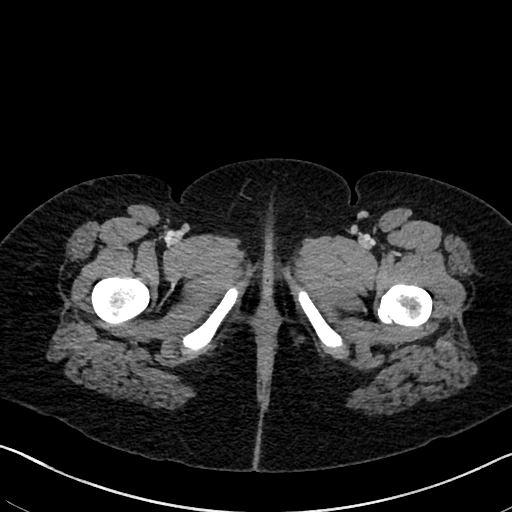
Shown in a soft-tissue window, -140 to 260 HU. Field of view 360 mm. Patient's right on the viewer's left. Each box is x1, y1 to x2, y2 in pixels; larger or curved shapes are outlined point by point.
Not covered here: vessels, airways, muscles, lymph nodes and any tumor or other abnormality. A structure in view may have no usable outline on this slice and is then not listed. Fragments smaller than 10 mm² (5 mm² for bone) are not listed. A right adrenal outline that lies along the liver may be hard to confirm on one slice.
Transverse CT slice, female, 9 years old, contrast given.
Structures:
| Label | Position |
|---|---|
| Rectum | x1=262 y1=304 x2=271 y2=319 |
| Upper right femur | x1=91 y1=277 x2=149 y2=323 |
| Upper left femur | x1=377 y1=284 x2=432 y2=326 |
| Remaining bones | outline [231, 288, 234, 288, 237, 292, 235, 301, 218, 324, 210, 340, 205, 345, 196, 350, 187, 347, 183, 342, 184, 338, 188, 334, 196, 330, 207, 320, 220, 304, 228, 290]; outline [300, 292, 305, 292, 307, 294, 324, 321, 340, 337, 340, 345, 334, 347, 328, 346, 321, 340, 300, 303] |
| Body surface (skin) | outline [262, 158, 312, 162, 350, 182, 384, 170, 418, 174, 460, 188, 510, 219, 510, 411, 463, 433, 438, 439, 416, 451, 390, 459, 330, 471, 268, 475, 204, 471, 116, 451, 90, 440, 61, 421, 0, 398, 2, 237, 45, 201, 88, 180, 139, 174, 157, 178, 179, 192, 219, 167] |